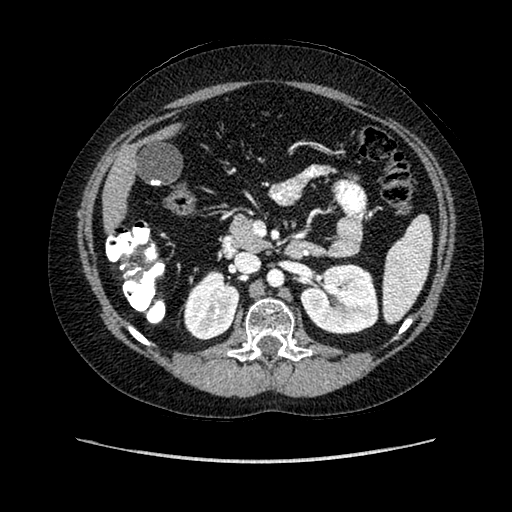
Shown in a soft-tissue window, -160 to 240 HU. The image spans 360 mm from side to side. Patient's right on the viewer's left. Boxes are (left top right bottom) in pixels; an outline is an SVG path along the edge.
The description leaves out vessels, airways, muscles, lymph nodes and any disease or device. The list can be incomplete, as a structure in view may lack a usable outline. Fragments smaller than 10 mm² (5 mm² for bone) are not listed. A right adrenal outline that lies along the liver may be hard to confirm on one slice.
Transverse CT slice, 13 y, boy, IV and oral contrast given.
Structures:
- Spinal canal: (258 336 279 355)
- Liver: outline M180 123L183 126L176 134L142 143L135 148L133 153L134 180L128 191L125 215L115 228L109 233H106L103 211L104 185L120 151L124 147L145 138L165 126Z
- Gallbladder: (135 141 183 185)
- Spleen: outline M421 213L427 214L431 220L432 250L428 272L419 294L406 313L395 323H389L384 318L382 307L386 255L388 249L405 233L412 220Z
- Pancreas: outline M237 214H243L250 219L252 221L251 230L267 244L268 246L259 253H253L244 249H240L235 245L234 236L230 231L229 227Z
- Duodenum: (222 234 237 259); (284 240 301 258)
- Small intestine: (145 242 158 260); outline M313 162L330 164L338 168L340 171L338 174L321 175L309 180L304 185L298 197L293 203L287 205H278L267 196L266 190L271 182L285 180Z; outline M350 173L359 176L367 196V212L362 225L363 239L361 249L356 255L347 257H329L313 254L300 245V240H309L321 246H328L336 239L338 235L337 221L345 215V212L336 200L333 188L338 180L346 178Z
- Large intestine: outline M141 216L147 219L151 228V237L143 251V257L152 263L160 260L164 263V271L157 289L164 297L165 317L159 323H151L143 313L131 306L122 291L120 273L106 255L107 238L118 228Z; (160 181 198 216); outline M369 123L376 124L393 134L411 161L415 178L413 208L406 216H397L378 199L375 187L376 169L353 159L355 131L360 126Z
- Right kidney: outline M213 271L221 274L223 282L227 286H233L237 290L239 298L233 318L227 329L213 337L203 339L196 337L187 328L184 320V310L191 290Z
- Left kidney: outline M339 265H355L366 270L374 285L377 319L373 324L359 331L334 333L323 329L312 320L301 300L302 292L312 287L321 289L330 298L335 292L324 286L323 273L328 268Z
- Bones: (129 327 148 344); outline M267 299L281 302L287 308L293 319L291 338L295 341L294 345L298 348L310 350V355L303 356L297 360L279 355L278 351L282 346V342L275 335L267 332L256 342L260 353L253 359L241 360L233 355H228L229 351L238 350L247 342L246 318L250 308L260 300Z; (399 319 411 332)
- Skin surface: outline M237 44L310 46L345 54L376 68L404 88L430 116L471 181L483 232V275L475 309L461 337L439 365L410 390L386 403L335 417L260 413L212 421L173 413L138 401L105 381L78 353L58 319L48 282V240L58 194L76 156L117 102L145 77L185 56Z